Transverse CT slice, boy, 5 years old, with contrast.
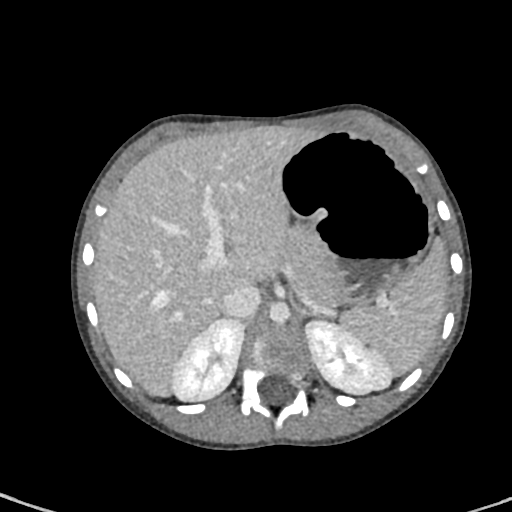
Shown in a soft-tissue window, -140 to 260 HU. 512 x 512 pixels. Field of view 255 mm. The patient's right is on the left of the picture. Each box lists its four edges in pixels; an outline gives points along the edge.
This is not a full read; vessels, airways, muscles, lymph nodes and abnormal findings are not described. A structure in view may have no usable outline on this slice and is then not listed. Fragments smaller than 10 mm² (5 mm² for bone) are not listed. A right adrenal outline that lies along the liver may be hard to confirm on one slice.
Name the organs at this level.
Liver, right kidney, vertebral canal, stomach, pancreas, left kidney and spleen.
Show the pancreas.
Outline (297, 224) (309, 228) (329, 253) (345, 292) (346, 299) (343, 302) (331, 306) (314, 302) (301, 290) (292, 276) (286, 262) (285, 246) (290, 229); area 7.9 cm².
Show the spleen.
Outline (438, 235) (443, 241) (447, 261) (445, 312) (437, 334) (421, 360) (406, 373) (394, 377) (390, 362) (345, 327) (340, 322) (340, 313) (381, 302) (414, 267) (425, 260); area 17.8 cm².
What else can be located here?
Liver: outline (262, 126) (320, 131) (292, 152) (278, 171) (278, 184) (287, 216) (281, 265) (257, 283) (235, 285) (225, 291) (220, 313) (193, 333) (173, 360) (168, 375) (170, 393) (153, 395) (123, 370) (102, 329) (95, 299) (94, 270) (104, 222) (124, 178) (157, 149) (189, 138); area 86.6 cm²
Right kidney: outline (224, 317) (235, 318) (244, 326) (237, 368) (233, 377) (227, 386) (213, 397) (191, 402) (179, 399) (171, 388) (175, 361) (194, 335); area 10.8 cm²
Vertebral canal: left=260, top=375, right=293, bottom=404
Stomach: outline (336, 131) (356, 132) (385, 146) (416, 181) (433, 218) (433, 236) (420, 261) (403, 277) (368, 300) (348, 295) (332, 254) (320, 237) (293, 213) (280, 184) (282, 168) (294, 153) (311, 140); area 42.0 cm²
Left kidney: outline (315, 319) (338, 324) (382, 356) (392, 371) (389, 385) (361, 395) (348, 393) (330, 384) (316, 367) (306, 339) (305, 326); area 10.5 cm²
Bone: left=82, top=244, right=94, bottom=264; left=87, top=303, right=97, bottom=325; left=95, top=205, right=106, bottom=215; left=114, top=368, right=131, bottom=387; left=177, top=404, right=204, bottom=413; outline (246, 370) (261, 371) (264, 374) (258, 380) (256, 384) (256, 390) (259, 397) (259, 404) (269, 412) (268, 416) (256, 411) (252, 407) (249, 409) (250, 411) (248, 414) (244, 414) (242, 412) (242, 403) (244, 401) (244, 372); outline (300, 391) (303, 391) (305, 396) (305, 402) (308, 411) (307, 413) (304, 415) (301, 411) (295, 414) (290, 414) (282, 421) (280, 426) (277, 426) (276, 422) (281, 412) (284, 408) (294, 402); left=336, top=396, right=355, bottom=406; left=399, top=368, right=421, bottom=390; left=417, top=164, right=427, bottom=173; left=437, top=201, right=450, bottom=219; left=442, top=313, right=453, bottom=338; left=450, top=253, right=462, bottom=273
Body surface (skin): outline (342, 104) (374, 108) (406, 127) (430, 152) (457, 202) (469, 247) (471, 292) (465, 326) (450, 358) (430, 388) (408, 409) (377, 429) (342, 443) (210, 449) (186, 443) (155, 429) (132, 414) (110, 392) (92, 364) (76, 324) (70, 282) (71, 252) (78, 217) (90, 188) (116, 150) (141, 128) (160, 118) (185, 113) (277, 116)